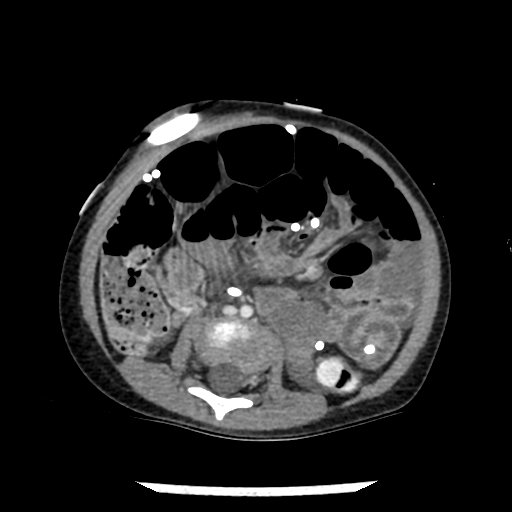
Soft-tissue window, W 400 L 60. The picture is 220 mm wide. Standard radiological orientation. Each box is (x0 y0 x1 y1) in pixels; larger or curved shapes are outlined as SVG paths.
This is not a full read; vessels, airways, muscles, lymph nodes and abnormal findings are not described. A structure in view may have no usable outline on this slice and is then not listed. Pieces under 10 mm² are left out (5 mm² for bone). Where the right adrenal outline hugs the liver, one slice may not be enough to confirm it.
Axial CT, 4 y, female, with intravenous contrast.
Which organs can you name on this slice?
Large bowel and small bowel.
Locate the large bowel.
Outline M138 181L155 183L172 202L177 218L172 237L150 269L167 306L171 329L145 357L122 355L113 349L104 327L98 291L100 245L124 198Z; (314 346 363 394).
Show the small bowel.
Outline M256 122L280 124L291 134L297 132L298 126L312 125L365 152L394 179L421 232L422 293L412 326L391 358L375 369L359 367L334 345L318 351L313 356L311 379L324 393L311 391L288 377L284 342L258 314L254 298L244 288L228 285L219 294L210 296L203 280L195 301L175 307L164 298L152 271L159 255L176 243L179 226L176 206L158 181L160 171L154 167L156 162L184 142Z.
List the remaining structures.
Bone: outline M190 387H201L217 396L224 398L243 397L249 399L252 402V404L249 407H240L230 410L226 412L223 417L219 420L216 418L215 411L213 408L204 399L188 391V388Z; (213 323 241 343); (241 329 245 336)
Body surface (skin): outline M215 99L296 104L354 125L386 149L429 206L449 255V309L430 369L416 394L398 411L360 425L298 439H227L155 421L124 407L100 391L74 360L60 323L59 287L64 257L84 203L134 138L152 120L173 108Z